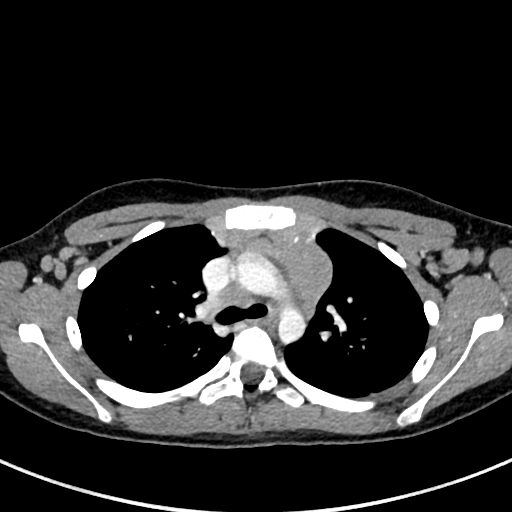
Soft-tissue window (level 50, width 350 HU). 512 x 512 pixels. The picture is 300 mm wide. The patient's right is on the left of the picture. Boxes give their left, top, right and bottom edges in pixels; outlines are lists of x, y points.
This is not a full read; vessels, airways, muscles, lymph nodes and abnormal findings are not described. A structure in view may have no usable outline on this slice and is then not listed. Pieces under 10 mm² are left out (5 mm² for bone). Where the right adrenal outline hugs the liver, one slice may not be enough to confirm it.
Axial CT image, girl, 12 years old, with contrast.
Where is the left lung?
Outline (325, 230) (336, 230) (365, 244) (400, 269) (417, 294) (427, 322) (423, 349) (410, 370) (392, 385) (364, 395) (347, 396) (317, 387) (299, 377) (289, 367) (284, 355) (289, 346) (301, 341) (319, 301) (332, 283) (332, 259) (318, 242) (319, 234) with a hole (328, 303) (332, 303) (345, 320) (346, 332) (340, 334) (332, 324) (325, 311) with a hole (327, 327) (333, 334) (323, 342) (318, 332).
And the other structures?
Right lung: outline (192, 225) (208, 230) (222, 253) (208, 260) (200, 270) (201, 288) (191, 295) (199, 299) (193, 306) (193, 314) (181, 311) (177, 315) (183, 323) (199, 322) (209, 326) (217, 336) (231, 336) (231, 345) (210, 369) (182, 385) (163, 391) (128, 387) (108, 375) (87, 353) (78, 324) (82, 296) (98, 272) (130, 245) (162, 230); left=217, top=307, right=246, bottom=323
Spinal canal: left=241, top=364, right=262, bottom=384
Thymus: outline (262, 237) (266, 237) (276, 248) (285, 248) (299, 242) (313, 241) (329, 258) (332, 268) (331, 280) (318, 298) (314, 306) (314, 313) (310, 318) (306, 315) (284, 269) (273, 259) (252, 248) (252, 243)
Esophagus: left=258, top=316, right=278, bottom=340
Bones: outline (21, 324) (35, 324) (39, 328) (46, 345) (57, 362) (109, 414) (109, 420) (106, 421) (100, 418) (93, 402) (66, 379) (52, 361) (47, 352) (39, 344) (35, 342) (24, 342) (21, 340) (18, 332) (18, 328); left=66, top=317, right=81, bottom=349; left=77, top=267, right=96, bottom=289; outline (253, 327) (267, 335) (275, 359) (283, 362) (296, 378) (329, 394) (358, 402) (371, 402) (372, 406) (350, 412) (313, 403) (274, 364) (269, 369) (277, 382) (269, 389) (261, 390) (259, 385) (268, 367) (251, 359) (240, 367) (241, 396) (226, 395) (209, 404) (200, 400) (202, 391) (227, 377) (228, 370) (207, 382) (193, 395) (184, 395) (178, 400) (143, 408) (121, 403) (97, 384) (99, 379) (105, 380) (152, 394) (176, 390) (206, 374) (224, 356) (229, 358) (231, 365) (239, 360) (240, 357) (233, 349) (234, 340) (243, 330); left=133, top=222, right=163, bottom=241; left=225, top=205, right=295, bottom=229; outline (286, 388) (290, 388) (296, 394) (303, 398) (303, 401) (297, 407) (286, 403) (278, 397) (276, 392) (284, 390); outline (379, 243) (386, 245) (398, 253) (405, 262) (405, 266) (402, 267) (388, 258) (378, 247); outline (496, 314) (500, 314) (503, 318) (503, 322) (500, 327) (496, 330) (484, 332) (476, 338) (471, 345) (464, 360) (457, 369) (427, 400) (417, 420) (408, 421) (408, 417) (403, 416) (399, 423) (398, 418) (401, 414) (435, 387) (459, 361) (468, 346) (473, 326) (476, 320) (481, 317) (492, 316); outline (431, 347) (435, 349) (434, 360) (427, 373) (419, 381) (415, 382) (413, 380) (412, 375) (413, 369) (423, 353); left=424, top=301, right=438, bottom=325
Skin surface: outline (143, 178) (169, 178) (245, 188) (336, 179) (372, 180) (402, 186) (479, 216) (510, 223) (510, 396) (438, 429) (402, 439) (348, 445) (276, 445) (239, 449) (160, 445) (99, 437) (47, 421) (1, 397) (1, 245) (30, 234) (96, 190)